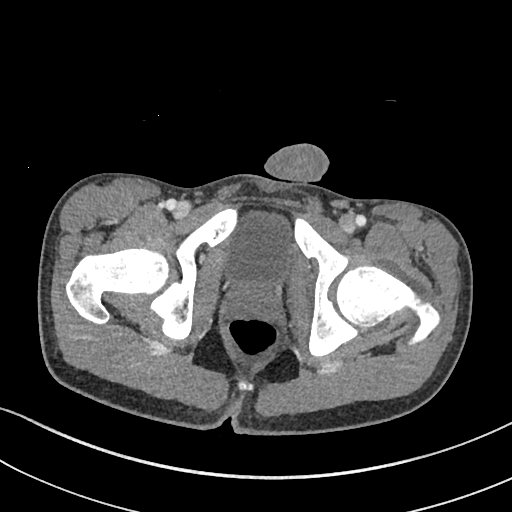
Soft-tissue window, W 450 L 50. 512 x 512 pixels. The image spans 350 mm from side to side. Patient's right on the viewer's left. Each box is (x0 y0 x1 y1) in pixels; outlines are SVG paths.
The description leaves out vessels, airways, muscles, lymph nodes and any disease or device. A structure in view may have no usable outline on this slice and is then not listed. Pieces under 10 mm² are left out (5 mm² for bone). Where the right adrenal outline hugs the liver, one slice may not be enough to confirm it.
CT, axial slice, 16-year-old boy, with contrast.
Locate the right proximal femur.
Outline M130 248H147L164 258L167 264L164 283L151 293L105 291L99 296V301L108 312V319L98 324L84 318L72 305L65 290L73 270L86 256Z.
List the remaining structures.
Rectum: (224 316 281 364)
Prostate: (224 288 282 313)
Urinary bladder: outline M251 211L278 213L289 221L292 238L290 268L287 278L277 287H244L230 282L226 277V257L234 231L241 218Z
Left proximal femur: outline M358 266L376 267L403 283L436 310L439 323L424 339L409 345L407 341L417 329L420 318L407 305L370 327L351 322L339 309L336 291L342 277Z
Other bones: outline M227 209L235 211V225L229 234L215 245L202 242L193 252L195 284L189 333L182 339L169 337L162 330L163 319L152 309L151 304L172 284L182 280V269L176 254L182 243L209 219Z; outline M298 219L307 222L347 259L345 267L329 285L327 297L337 314L343 320H348L357 333L325 355H313L309 347L316 281L320 267L314 257H307L304 254L296 241L295 226Z
Skin surface: outline M294 144H309L323 152L327 166L322 182L328 189L350 198L400 200L425 206L444 216L461 235L473 277L469 327L455 366L428 401L390 421L352 431L306 437H254L226 425L206 431H190L155 423L80 395L54 378L40 344L38 271L48 220L69 188L89 176L103 173L135 174L175 186H200L228 176L256 174L274 153Z